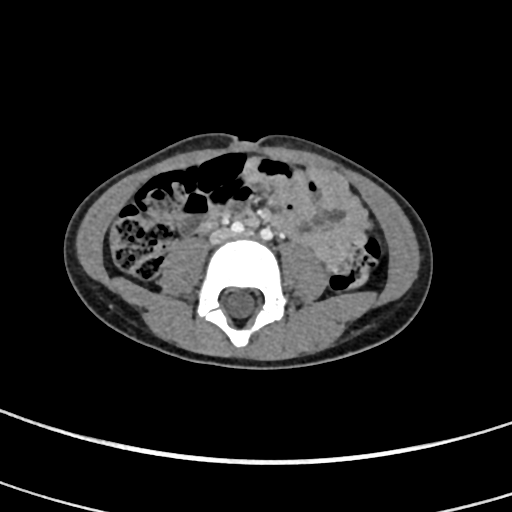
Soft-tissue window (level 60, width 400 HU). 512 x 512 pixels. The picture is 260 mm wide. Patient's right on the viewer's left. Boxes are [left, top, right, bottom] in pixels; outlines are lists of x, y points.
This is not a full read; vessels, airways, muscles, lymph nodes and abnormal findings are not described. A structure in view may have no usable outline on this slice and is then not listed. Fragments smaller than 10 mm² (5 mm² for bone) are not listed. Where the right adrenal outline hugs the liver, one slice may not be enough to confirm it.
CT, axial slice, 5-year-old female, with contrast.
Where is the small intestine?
Outline 234,151 256,152 289,162 323,166 341,174 371,217 372,226 364,243 349,250 327,271 311,248 291,241 269,224 264,206 256,197 248,202 261,220 259,226 248,227 230,216 220,215 220,225 207,235 182,237 178,230 179,219 188,196 199,189 200,163 212,156.
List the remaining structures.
- Large intestine: outline 187,165 197,167 198,187 185,198 177,221 177,237 160,275 145,280 126,273 114,263 110,250 110,228 118,212 146,180; outline 373,233 379,238 383,253 379,264 371,273 367,281 363,285 354,289 345,291 332,290 328,284 332,269 348,253 360,249 365,244 368,237
- Bones: outline 244,241 259,244 271,252 277,264 281,294 285,302 283,314 279,319 252,331 245,345 236,346 218,325 198,313 198,307 214,254 228,242 with a hole 226,286 256,287 263,292 263,309 249,330 232,329 226,323 222,312 216,308 218,294
- Skin surface: outline 212,133 248,140 271,135 303,138 349,158 394,188 421,219 431,246 431,280 425,299 413,319 387,341 348,357 286,369 241,369 196,363 168,355 122,335 95,316 76,293 64,261 66,230 74,212 94,189 118,172 175,142